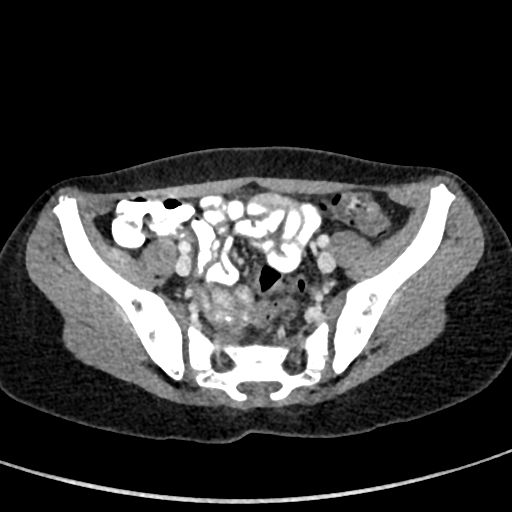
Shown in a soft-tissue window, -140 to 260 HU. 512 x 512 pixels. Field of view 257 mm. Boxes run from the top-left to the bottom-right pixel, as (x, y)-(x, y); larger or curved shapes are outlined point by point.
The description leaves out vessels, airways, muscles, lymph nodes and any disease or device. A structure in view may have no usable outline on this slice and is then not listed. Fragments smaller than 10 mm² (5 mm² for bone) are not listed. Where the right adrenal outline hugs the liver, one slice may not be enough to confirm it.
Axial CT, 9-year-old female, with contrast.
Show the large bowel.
Outline (138, 195) (151, 200) (160, 201) (163, 204) (163, 207) (153, 213) (146, 212) (142, 216) (141, 227) (145, 237) (143, 243) (137, 247) (125, 247) (119, 245) (115, 241) (112, 235) (111, 222) (115, 217) (115, 209) (118, 202); outline (264, 261) (284, 274) (304, 273) (309, 288) (305, 299) (296, 311) (285, 313) (269, 326) (257, 329) (251, 321) (255, 300) (252, 278) (259, 265); outline (345, 191) (367, 191) (371, 193) (380, 208) (389, 217) (392, 224) (390, 231) (383, 237) (374, 240) (333, 217) (324, 216) (319, 213) (316, 207) (317, 199) (331, 193).
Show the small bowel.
Outline (259, 192) (295, 196) (312, 203) (322, 224) (307, 242) (298, 267) (290, 272) (272, 265) (262, 250) (241, 235) (233, 242) (229, 256) (240, 280) (252, 291) (253, 302) (245, 338) (227, 341) (210, 326) (196, 301) (191, 285) (192, 244) (186, 239) (147, 238) (143, 217) (163, 210) (163, 201) (168, 197) (193, 204) (209, 195) (240, 199).
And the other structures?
- Bone: outline (61, 196) (75, 199) (83, 230) (102, 261) (131, 284) (160, 297) (173, 316) (181, 332) (184, 369) (179, 379) (169, 375) (150, 357) (131, 322) (124, 319) (125, 312) (121, 306) (72, 260) (59, 218) (53, 210); outline (322, 322) (328, 327) (327, 354) (324, 356) (324, 366) (318, 371) (319, 379) (312, 385) (293, 388) (282, 399) (274, 400) (270, 397) (270, 394) (282, 387) (276, 380) (241, 381) (236, 389) (246, 396) (244, 400) (235, 400) (223, 389) (203, 386) (196, 380) (200, 372) (206, 371) (194, 369) (190, 364) (190, 326) (217, 346) (209, 355) (210, 368) (216, 373) (231, 371) (236, 366) (224, 348) (257, 345) (286, 349) (280, 365) (288, 375) (293, 376) (306, 370) (308, 353) (305, 343); outline (440, 184) (454, 198) (447, 211) (439, 245) (431, 257) (395, 290) (366, 344) (337, 373) (332, 366) (334, 338) (348, 291) (361, 281) (382, 272) (405, 251) (425, 218) (430, 190)
- Body surface (skin): outline (245, 146) (306, 147) (393, 164) (434, 167) (451, 172) (469, 184) (510, 233) (510, 367) (485, 389) (443, 413) (347, 439) (256, 434) (225, 445) (144, 441) (58, 421) (1, 394) (1, 242) (33, 202) (54, 184) (69, 178) (110, 172) (184, 152)